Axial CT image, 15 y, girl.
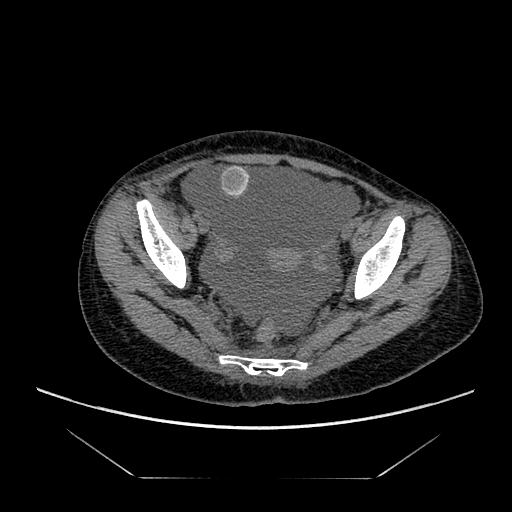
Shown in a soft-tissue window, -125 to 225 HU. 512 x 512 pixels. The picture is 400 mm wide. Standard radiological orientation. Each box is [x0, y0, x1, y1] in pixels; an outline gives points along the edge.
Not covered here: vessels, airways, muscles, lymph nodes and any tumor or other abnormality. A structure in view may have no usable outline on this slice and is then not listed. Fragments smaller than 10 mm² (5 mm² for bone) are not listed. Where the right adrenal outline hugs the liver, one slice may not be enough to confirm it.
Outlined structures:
Gonads (ovaries): [213, 243, 236, 262]; [305, 249, 327, 270]
Small intestine: [221, 165, 249, 195]
Rectum: [255, 318, 276, 343]
Uterus and cervix: [269, 247, 302, 272]
Bones: outline 142,200 149,202 158,223 183,255 186,277 182,287 178,287 172,283 163,274 146,250 137,210 137,204; outline 222,356 243,356 247,358 259,359 295,360 298,362 305,363 306,366 303,369 297,367 290,367 285,370 281,375 275,375 271,373 276,370 274,367 255,367 254,369 258,373 250,374 238,363 222,363 220,361 220,358; outline 397,216 402,219 404,230 401,249 395,265 379,287 369,294 357,298 354,294 354,287 360,261 365,253 383,237 390,223
Skin surface: outline 238,130 284,132 323,142 364,162 438,208 465,243 479,281 482,311 471,334 405,379 363,395 319,403 270,403 252,407 201,403 166,393 130,374 108,357 90,334 78,296 82,245 97,207 111,187 143,161 197,138